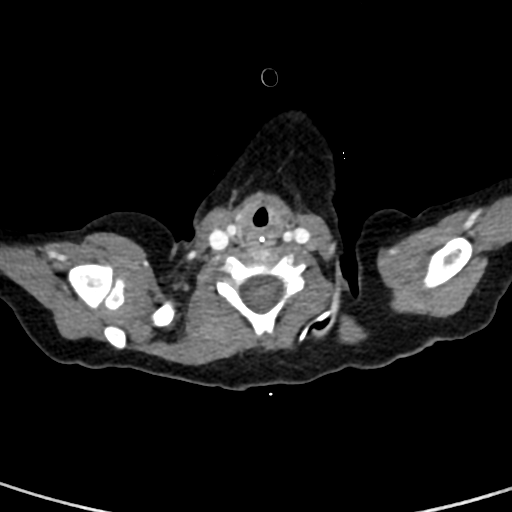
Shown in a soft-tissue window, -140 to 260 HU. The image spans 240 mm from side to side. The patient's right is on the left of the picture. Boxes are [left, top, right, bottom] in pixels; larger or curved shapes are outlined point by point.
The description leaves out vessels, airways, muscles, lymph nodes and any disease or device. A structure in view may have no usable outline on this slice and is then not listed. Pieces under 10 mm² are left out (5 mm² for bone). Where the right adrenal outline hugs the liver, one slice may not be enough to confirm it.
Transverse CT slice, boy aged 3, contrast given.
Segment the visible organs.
[{"structure": "spinal canal", "location": ["[241, 276, 283, 313]"]},
{"structure": "esophagus", "location": ["[246, 232, 275, 246]"]},
{"structure": "bones", "location": ["[69, 265, 123, 309]", "[104, 327, 125, 347]", "[153, 303, 173, 325]", "outline 218,282 226,282 229,284 236,291 242,303 248,309 256,314 267,313 283,300 283,303 274,318 273,327 271,331 270,332 264,330 258,334 250,320 218,291", "outline 290,256 292,260 291,265 293,267 301,264 305,266 299,274 303,280 303,286 301,289 285,298 284,297 286,295 287,287 282,277 272,273 262,272 250,275 237,283 232,277 231,273 225,268 227,263 226,261 234,257 246,267 263,265 270,270 284,257", "outline 454,238 463,238 471,246 471,254 468,260 455,274 445,281 434,286 427,286 425,278 428,273 428,268 432,256"]},
{"structure": "skin surface", "location": ["outline 283,114 306,118 324,138 333,161 338,216 343,229 350,235 378,211 416,212 510,177 510,292 483,327 467,336 438,343 381,367 341,371 298,384 225,389 135,370 91,368 58,361 43,352 15,316 1,304 1,227 64,230 106,214 127,211 147,214 182,232 189,227 205,196 248,141 264,124"]}]